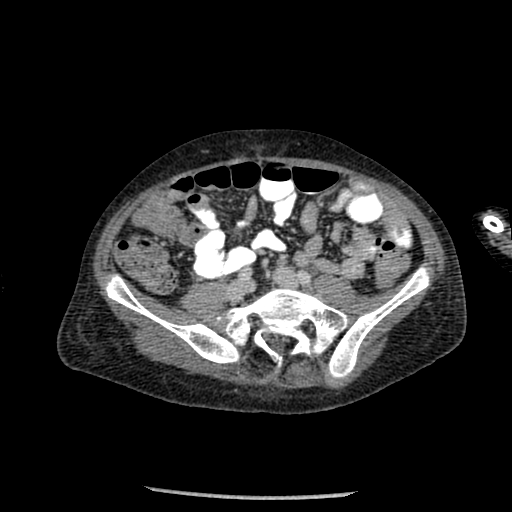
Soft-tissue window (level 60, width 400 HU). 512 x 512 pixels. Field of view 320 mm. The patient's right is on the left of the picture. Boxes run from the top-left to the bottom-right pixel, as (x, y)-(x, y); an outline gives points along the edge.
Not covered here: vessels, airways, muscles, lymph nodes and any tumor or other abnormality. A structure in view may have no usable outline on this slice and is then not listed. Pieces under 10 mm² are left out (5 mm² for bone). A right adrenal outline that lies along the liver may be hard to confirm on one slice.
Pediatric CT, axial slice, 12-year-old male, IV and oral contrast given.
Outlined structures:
Large bowel at outline (133, 235) (147, 236) (163, 245) (169, 251) (170, 260) (178, 272) (177, 285) (170, 293) (160, 293) (139, 284) (117, 265) (113, 254) (115, 241); (375, 239)-(411, 287). Small bowel: outline (245, 161) (328, 168) (380, 187) (393, 196) (405, 212) (413, 231) (412, 247) (405, 248) (385, 236) (377, 246) (373, 260) (357, 280) (323, 273) (309, 266) (299, 267) (292, 260) (306, 241) (299, 219) (307, 204) (319, 202) (321, 193) (312, 196) (301, 193) (289, 218) (279, 227) (272, 221) (272, 206) (266, 201) (261, 205) (255, 222) (247, 228) (238, 229) (236, 222) (246, 212) (249, 192) (210, 191) (208, 195) (226, 236) (227, 250) (248, 246) (258, 232) (268, 227) (285, 243) (287, 251) (263, 249) (243, 269) (219, 278) (205, 278) (193, 269) (194, 249) (131, 224) (130, 217) (135, 207) (155, 189) (210, 168). Bone at outline (115, 276) (118, 276) (123, 281) (136, 300) (150, 313) (178, 326) (198, 323) (204, 325) (227, 340) (235, 348) (238, 355) (237, 359) (224, 363) (209, 360) (200, 355) (173, 331) (150, 317) (109, 297) (106, 288); outline (277, 289) (294, 290) (316, 298) (344, 314) (347, 321) (345, 326) (320, 352) (311, 354) (304, 351) (292, 353) (299, 341) (292, 335) (271, 330) (263, 331) (260, 335) (267, 346) (281, 357) (279, 366) (254, 340) (255, 334) (265, 323) (258, 313) (251, 312) (246, 316) (249, 331) (242, 343) (236, 343) (226, 331) (231, 320) (228, 316) (230, 310) (248, 306) with a hole (304, 318) (314, 322) (318, 335) (316, 341) (308, 339) (295, 329) (294, 327); outline (420, 268) (425, 269) (428, 284) (397, 305) (369, 330) (357, 349) (356, 360) (351, 370) (342, 376) (333, 375) (329, 367) (330, 360) (348, 330) (361, 316) (376, 310) (388, 302); (483, 215)-(503, 232). The body surface (skin) is at outline (257, 128) (302, 130) (337, 140) (395, 174) (433, 209) (451, 237) (461, 271) (466, 325) (459, 343) (429, 365) (367, 397) (334, 409) (304, 414) (236, 412) (171, 403) (68, 366) (58, 353) (58, 330) (74, 291) (84, 248) (107, 206) (142, 170) (177, 146) (215, 132); (473, 207)-(511, 269).